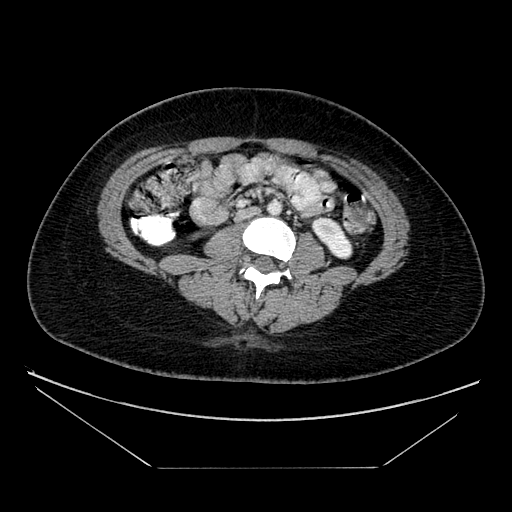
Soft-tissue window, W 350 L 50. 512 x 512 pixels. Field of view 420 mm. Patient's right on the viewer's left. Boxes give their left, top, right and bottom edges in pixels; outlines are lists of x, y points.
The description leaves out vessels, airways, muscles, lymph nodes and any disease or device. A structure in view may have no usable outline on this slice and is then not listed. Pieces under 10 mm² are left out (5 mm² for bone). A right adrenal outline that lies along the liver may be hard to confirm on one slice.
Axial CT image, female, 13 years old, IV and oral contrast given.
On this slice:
The small intestine is at outline (261, 152) (284, 156) (307, 170) (326, 170) (337, 184) (333, 209) (313, 217) (301, 217) (286, 193) (268, 175) (254, 183) (236, 181) (226, 200) (227, 218) (216, 226) (198, 225) (189, 209) (193, 183) (202, 169) (202, 158) (209, 160) (215, 168) (226, 154) (239, 153) (250, 159); about 42.0 cm² on this slice. The large intestine is at outline (181, 158) (196, 160) (199, 164) (199, 172) (191, 181) (191, 190) (185, 197) (180, 214) (172, 224) (175, 237) (160, 247) (148, 245) (131, 230) (128, 220) (130, 194) (137, 184) (155, 173) (162, 164); left=342, top=191, right=376, bottom=235; about 36.1 cm² on this slice. Left kidney at outline (317, 218) (328, 218) (335, 221) (338, 224) (344, 236) (350, 244) (350, 255) (346, 257) (338, 257) (330, 250) (328, 246) (316, 234) (312, 227) (312, 223); about 6.4 cm² on this slice. The skeleton is at left=242, top=217, right=295, bottom=261; outline (249, 267) (252, 267) (263, 274) (278, 272) (280, 274) (279, 281) (277, 283) (270, 283) (266, 285) (262, 289) (257, 298) (255, 296) (256, 285) (253, 281) (247, 279) (244, 276) (245, 271); left=284, top=270, right=290, bottom=277. Outer skin contour: outline (231, 86) (281, 88) (325, 98) (361, 114) (417, 159) (458, 209) (479, 255) (485, 286) (483, 305) (475, 325) (463, 339) (438, 355) (377, 377) (329, 385) (272, 385) (249, 381) (183, 381) (138, 373) (75, 351) (44, 331) (28, 300) (28, 260) (50, 203) (78, 161) (106, 131) (143, 108) (187, 92).